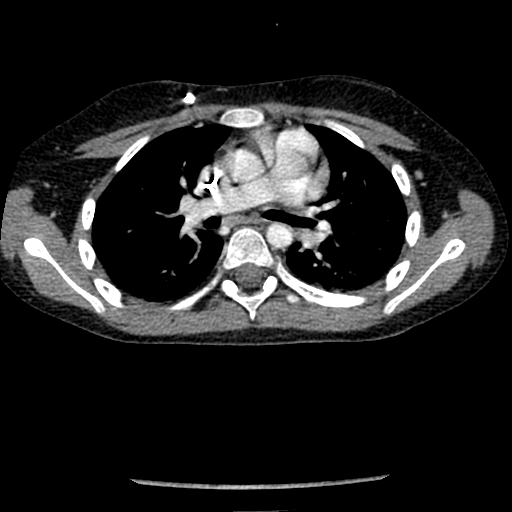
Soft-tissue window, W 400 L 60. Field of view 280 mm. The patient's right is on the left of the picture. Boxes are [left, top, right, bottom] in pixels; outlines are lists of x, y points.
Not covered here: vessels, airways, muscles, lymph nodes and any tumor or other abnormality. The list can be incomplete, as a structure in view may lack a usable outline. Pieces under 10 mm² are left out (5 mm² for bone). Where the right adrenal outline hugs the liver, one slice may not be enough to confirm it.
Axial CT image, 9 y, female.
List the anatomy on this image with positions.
| Organ or tissue | Where |
|---|---|
| Vertebral canal | outline 244,264 253,264 258,267 261,271 262,278 258,285 253,287 246,287 238,283 236,280 236,271 240,266 |
| Right lung | outline 205,126 224,126 229,132 190,182 186,175 188,159 183,160 177,179 182,190 178,193 177,208 168,213 158,209 153,212 164,219 181,217 175,240 179,244 187,237 195,245 185,264 187,266 198,258 202,250 204,241 200,232 210,232 221,240 217,258 207,273 182,293 172,287 165,293 146,295 123,287 111,276 94,246 92,232 98,201 123,168 151,142 179,128 196,130 with a hole 170,266 179,276 164,282 167,275 157,276 156,273 |
| Left lung | outline 292,247 295,247 295,251 300,255 299,260 302,263 308,255 310,255 313,258 310,264 301,268 304,271 296,271 288,264 288,253; outline 316,126 342,136 366,152 389,174 399,191 405,209 401,244 395,258 373,277 365,279 343,265 338,268 326,260 321,251 322,244 328,239 334,250 345,250 335,235 336,231 355,236 380,252 386,250 361,233 335,223 329,216 329,212 341,204 344,192 328,198 332,165 324,146 311,131 with a hole 343,169 348,171 344,183 340,175 |
| Heart | outline 283,127 302,128 319,144 328,166 325,191 310,202 293,206 244,208 227,203 218,193 214,181 218,161 240,144 |
| Thymus | [247, 124, 274, 136] |
| Esophagus | [225, 216, 260, 224] |
| Bone | outline 32,237 37,238 41,241 51,257 73,282 100,301 103,310 97,311 87,299 78,293 62,277 51,263 41,257 33,256 28,253 24,247 24,242 28,238; outline 81,239 85,240 90,245 95,256 90,269 88,269 81,260 78,248 78,244; [81, 199, 94, 229]; outline 97,278 102,279 111,284 120,293 120,307 112,305 98,291 94,282 94,280; outline 145,137 147,137 147,140 121,168 116,170 116,166 124,153 134,143; outline 204,288 208,289 190,305 184,308 172,309 175,305 192,297; outline 269,276 273,276 276,279 275,287 254,309 255,313 253,318 250,316 250,311 245,306 228,295 222,288 223,282 225,280 230,280 237,287 238,290 236,293 239,296 252,297 263,291 264,282; outline 238,109 254,110 261,114 262,119 259,123 250,126 236,126 225,123 225,114 231,110; outline 245,228 253,230 261,236 272,260 271,263 258,265 252,261 245,261 234,267 225,267 224,263 228,262 227,247 230,243 230,240 236,232; outline 278,264 280,264 289,275 309,286 330,293 358,296 364,299 361,303 348,307 325,306 314,301 310,301 288,285 282,279 278,273; outline 329,122 333,122 335,124 343,126 353,132 359,138 363,146 354,143 332,128 328,124; outline 452,239 459,239 464,243 464,248 462,251 456,257 443,261 435,267 418,287 402,299 390,312 386,312 384,310 387,304 396,296 398,296 413,285 437,260 446,244; outline 406,260 409,262 409,265 403,278 395,287 390,290 387,290 387,275 391,269; outline 395,164 402,168 408,178 410,188 409,193 407,194 401,191 392,174 392,167; outline 415,211 418,213 420,217 420,227 418,237 415,243 413,245 410,245 406,239 406,225 409,217 |
| Body surface (skin) | outline 322,74 356,76 394,90 456,137 484,168 510,222 510,250 489,282 465,302 403,333 371,341 282,345 143,344 108,339 61,321 27,304 1,283 1,210 22,154 48,130 105,94 139,82 172,80 237,85 |